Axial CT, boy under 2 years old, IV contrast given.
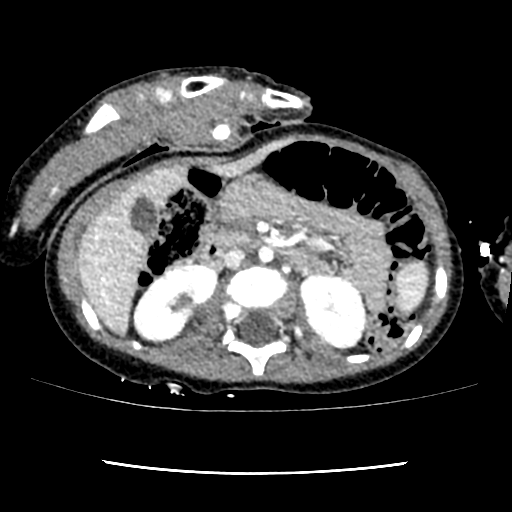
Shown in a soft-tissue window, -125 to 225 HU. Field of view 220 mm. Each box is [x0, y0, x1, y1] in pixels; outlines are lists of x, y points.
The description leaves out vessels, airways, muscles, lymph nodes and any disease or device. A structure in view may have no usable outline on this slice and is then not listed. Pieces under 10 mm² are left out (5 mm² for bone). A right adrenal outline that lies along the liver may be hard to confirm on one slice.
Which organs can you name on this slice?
Liver, gallbladder, right kidney, large intestine, duodenum, pancreas, small intestine, spinal canal, left kidney and spleen.
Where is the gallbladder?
At [130, 192, 158, 239]; 1.9 cm².
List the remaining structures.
Liver: outline 174,166 183,170 183,178 166,199 159,203 140,191 131,201 128,223 143,237 143,244 135,271 125,334 119,335 101,319 84,289 79,268 80,238 89,222 120,193 145,176; outline 288,138 295,139 270,149 252,167 237,175 228,176 209,168 210,166 231,163 262,146; 15.0 cm²
Right kidney: outline 189,264 206,265 214,270 216,282 212,293 192,309 180,333 175,337 161,341 143,338 134,325 134,313 140,299 164,273; 7.6 cm²
Large intestine: outline 191,165 215,172 225,179 217,198 217,224 192,262 170,267 144,290 139,291 135,286 144,245 155,237 162,205 181,186; outline 301,138 341,144 386,166 413,198 431,236 431,254 423,261 406,264 394,275 397,309 407,314 415,310 419,318 410,333 385,353 374,354 364,345 368,313 378,311 383,305 392,256 383,238 385,225 379,220 290,193 260,168 259,162 268,152; 33.3 cm²
Duodenum: outline 249,238 258,240 261,242 262,245 251,253 236,247 228,249 224,254 224,265 223,269 220,272 217,272 211,266 205,263 198,262 197,259 199,253 204,246 210,241 214,241 221,245 236,245 244,242; [274, 248, 289, 262]; 2.0 cm²
Pancreas: [214, 230, 246, 244]
Small intestine: outline 250,171 258,171 270,184 288,194 383,225 382,241 390,256 378,308 368,309 359,289 346,276 303,276 292,268 290,249 294,245 302,243 316,253 326,253 335,248 327,239 301,229 286,236 263,219 255,223 254,232 220,225 219,205 224,188 231,180; 18.2 cm²
Spinal canal: [238, 311, 276, 346]
Left kidney: outline 310,276 342,277 350,281 357,289 363,302 365,324 359,339 351,347 341,349 329,344 310,326 300,296 300,286; 6.8 cm²
Spleen: [396, 263, 427, 311]; 2.3 cm²
Bones: [82, 300, 99, 329]; [86, 104, 119, 132]; [157, 89, 170, 101]; [181, 76, 221, 97]; [212, 124, 229, 139]; outline 229,329 231,330 234,336 233,338 236,341 242,342 254,348 260,348 278,341 283,342 286,345 286,348 282,352 272,354 265,362 262,373 260,375 256,375 253,372 253,368 249,360 242,354 236,351 229,350 228,344 223,342 224,336; [224, 267, 286, 319]; [264, 89, 302, 108]; [347, 355, 368, 363]; [405, 325, 421, 347]; [435, 268, 446, 298]
Skin surface: outline 178,66 235,66 268,76 302,93 321,122 412,160 439,191 453,230 472,266 490,244 510,234 489,252 477,268 477,277 487,294 498,302 507,298 510,301 501,305 491,303 475,284 470,284 451,324 426,355 384,381 333,395 298,395 278,391 192,393 173,379 142,385 123,379 95,363 60,328 50,308 41,274 30,267 1,264 4,213 1,205 28,155 85,102 133,76